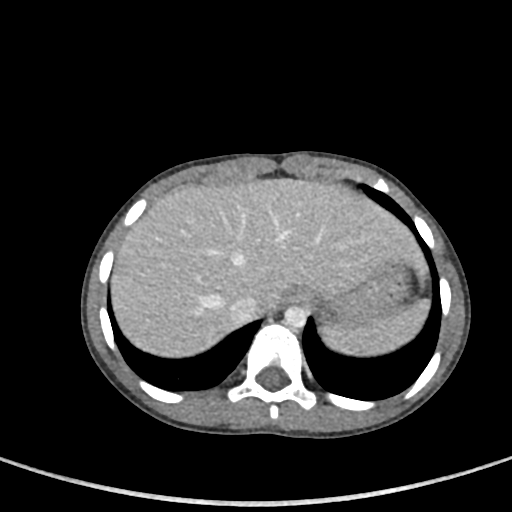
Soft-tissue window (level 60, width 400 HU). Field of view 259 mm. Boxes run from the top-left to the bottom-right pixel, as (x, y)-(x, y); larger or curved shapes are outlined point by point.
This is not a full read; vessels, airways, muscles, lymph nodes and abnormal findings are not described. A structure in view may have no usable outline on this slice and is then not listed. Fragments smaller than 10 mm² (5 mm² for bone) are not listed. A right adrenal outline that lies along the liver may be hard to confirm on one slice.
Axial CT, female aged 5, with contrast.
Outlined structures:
| Organ or tissue | Where |
|---|---|
| Spinal canal | outline (267, 366) (278, 366) (284, 370) (287, 379) (285, 385) (282, 388) (270, 391) (260, 384) (258, 381) (258, 375) (261, 370) |
| Right lung | outline (256, 323) (257, 328) (236, 365) (218, 383) (199, 389) (167, 389) (146, 380) (128, 364) (114, 336) (115, 326) (134, 348) (144, 354) (161, 360) (192, 361) (214, 349) (235, 332) |
| Left lung | outline (436, 285) (439, 296) (439, 328) (435, 346) (421, 372) (404, 389) (379, 399) (357, 399) (334, 393) (318, 381) (304, 352) (304, 331) (310, 321) (323, 347) (334, 356) (352, 363) (382, 364) (399, 357) (425, 329) (434, 304); outline (365, 187) (369, 187) (376, 190) (390, 198) (408, 216) (413, 225) (413, 228) (407, 223) (405, 223) (392, 211) (371, 197) (365, 191) |
| Esophagus | outline (292, 285) (305, 285) (312, 288) (317, 294) (315, 302) (312, 305) (305, 306) (288, 303) (284, 301) (284, 291) (287, 287) |
| Liver | outline (260, 178) (326, 182) (350, 188) (367, 197) (412, 234) (427, 272) (425, 288) (419, 288) (413, 269) (401, 262) (323, 301) (312, 286) (291, 283) (283, 288) (280, 303) (274, 309) (230, 331) (200, 353) (165, 357) (138, 348) (118, 324) (110, 290) (112, 267) (128, 232) (157, 198) (175, 187) (190, 183) (217, 187) |
| Spleen | outline (422, 298) (430, 300) (429, 310) (422, 325) (409, 341) (386, 353) (367, 357) (341, 353) (331, 348) (322, 339) (318, 330) (319, 325) (341, 330) (356, 330) |
| Stomach | outline (397, 265) (406, 266) (413, 278) (413, 294) (407, 301) (356, 327) (335, 326) (319, 320) (318, 310) (322, 304) |
| Skeleton | (100, 253)-(113, 281); (100, 309)-(113, 346); (125, 200)-(145, 224); outline (142, 383) (146, 383) (161, 390) (176, 394) (180, 397) (180, 399) (173, 403) (156, 399) (142, 388); outline (273, 324) (289, 330) (297, 341) (301, 355) (299, 373) (301, 382) (315, 398) (313, 405) (309, 408) (303, 407) (292, 399) (272, 402) (249, 395) (234, 401) (229, 397) (229, 392) (241, 385) (246, 378) (248, 355) (256, 336) (264, 327) with a hole (274, 359) (286, 371) (291, 382) (278, 391) (270, 392) (260, 386) (254, 377); (270, 406)-(277, 417); outline (331, 395) (368, 402) (371, 405) (366, 409) (346, 409) (335, 404) (330, 398); (375, 180)-(387, 190); outline (435, 355) (439, 357) (439, 362) (433, 375) (415, 393) (412, 395) (408, 395) (408, 393) (420, 375); (415, 218)-(433, 245); (440, 280)-(450, 312) |
| Outer skin contour | outline (295, 151) (340, 154) (381, 168) (402, 183) (441, 227) (461, 264) (469, 293) (469, 330) (455, 367) (442, 385) (414, 411) (383, 428) (350, 437) (298, 439) (266, 434) (203, 433) (156, 419) (133, 404) (107, 379) (94, 361) (84, 338) (80, 310) (82, 285) (101, 234) (116, 212) (141, 186) (173, 166) (226, 154) |